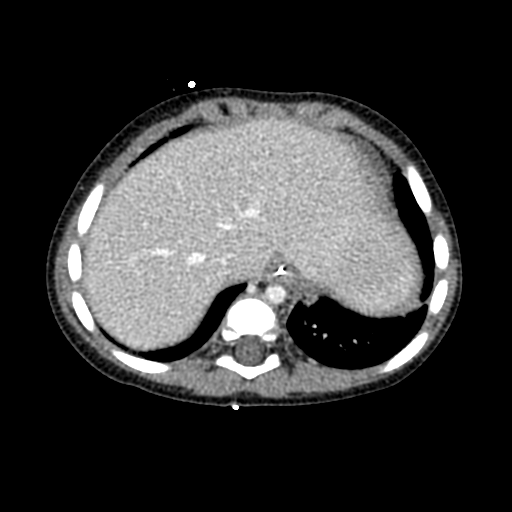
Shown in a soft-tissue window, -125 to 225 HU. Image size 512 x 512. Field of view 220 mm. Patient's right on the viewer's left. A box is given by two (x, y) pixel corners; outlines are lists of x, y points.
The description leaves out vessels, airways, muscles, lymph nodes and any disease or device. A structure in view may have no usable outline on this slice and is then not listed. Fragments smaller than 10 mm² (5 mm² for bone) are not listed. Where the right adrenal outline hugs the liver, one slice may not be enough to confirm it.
CT, axial slice, 2-year-old male, contrast-enhanced.
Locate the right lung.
Outline (237, 286) (241, 288) (227, 304) (216, 327) (200, 345) (175, 359) (155, 359) (150, 356) (151, 353) (159, 352) (161, 350) (169, 350) (178, 347) (181, 350) (199, 330) (216, 299) (224, 291).
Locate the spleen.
Outline (399, 231) (403, 234) (415, 261) (418, 281) (412, 296) (397, 309) (382, 314) (360, 311) (332, 293) (317, 279) (326, 278) (345, 269).
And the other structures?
- Liver: outline (268, 118) (303, 122) (338, 137) (354, 156) (381, 210) (395, 222) (394, 233) (349, 264) (326, 275) (306, 275) (290, 260) (273, 257) (255, 275) (220, 287) (193, 327) (171, 343) (138, 348) (116, 337) (94, 313) (84, 281) (88, 237) (107, 197) (145, 158) (190, 132)
- Vertebral canal: outline (244, 335) (258, 336) (264, 344) (263, 356) (261, 360) (254, 365) (242, 364) (238, 362) (235, 358) (234, 349) (236, 342) (241, 336)
- Esophagus: outline (274, 260) (283, 260) (290, 263) (295, 268) (296, 278) (293, 283) (288, 284) (270, 281) (264, 277) (263, 274) (265, 268) (270, 262)
- Left lung: outline (323, 299) (368, 320) (405, 319) (420, 309) (423, 309) (424, 315) (417, 330) (388, 357) (362, 367) (338, 367) (307, 352) (288, 328) (288, 320) (297, 306) (309, 310) with a hole (304, 318) (309, 323) (317, 323) (317, 336) (313, 336) (312, 330) (301, 323); outline (397, 175) (400, 175) (405, 179) (409, 191) (425, 219) (429, 239) (431, 241) (431, 253) (433, 260) (431, 274) (429, 277) (429, 287) (426, 292) (425, 288) (429, 275) (426, 271) (426, 264) (422, 258) (418, 244) (413, 237) (410, 228) (400, 214) (400, 208) (396, 200) (396, 191) (394, 188) (394, 179)
- Bone: (67, 244)-(81, 280); (72, 292)-(93, 330); outline (99, 185) (102, 186) (102, 193) (99, 203) (89, 226) (81, 234) (78, 231) (79, 215) (92, 191); outline (115, 351) (122, 352) (151, 362) (163, 364) (167, 366) (167, 369) (162, 372) (155, 373) (143, 372) (124, 363) (114, 354); outline (274, 354) (277, 356) (278, 365) (267, 371) (259, 373) (251, 378) (247, 378) (236, 371) (219, 365) (216, 362) (221, 357) (229, 356) (238, 364) (243, 366) (254, 367) (262, 365) (268, 357); outline (248, 298) (259, 300) (270, 308) (274, 315) (274, 324) (264, 333) (274, 335) (275, 337) (273, 339) (264, 339) (256, 333) (243, 333) (234, 339) (228, 340) (224, 338) (224, 330) (234, 330) (227, 324) (230, 309) (240, 300); outline (422, 333) (426, 333) (427, 337) (419, 350) (402, 364) (385, 371) (384, 369) (388, 363); (408, 167)-(430, 211); (430, 280)-(447, 313); (434, 235)-(448, 268)
- Body surface (skin): outline (208, 87) (315, 91) (343, 96) (383, 115) (418, 149) (441, 189) (453, 220) (462, 283) (457, 309) (446, 332) (427, 358) (406, 377) (377, 391) (325, 403) (259, 407) (203, 405) (169, 399) (118, 382) (93, 367) (67, 340) (48, 299) (46, 260) (55, 225) (74, 186) (105, 144) (136, 116) (176, 94)